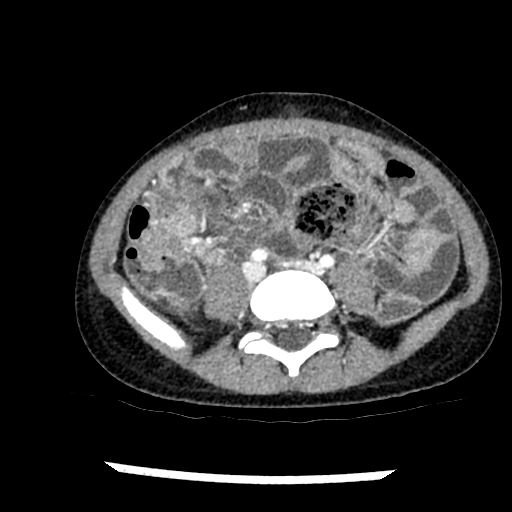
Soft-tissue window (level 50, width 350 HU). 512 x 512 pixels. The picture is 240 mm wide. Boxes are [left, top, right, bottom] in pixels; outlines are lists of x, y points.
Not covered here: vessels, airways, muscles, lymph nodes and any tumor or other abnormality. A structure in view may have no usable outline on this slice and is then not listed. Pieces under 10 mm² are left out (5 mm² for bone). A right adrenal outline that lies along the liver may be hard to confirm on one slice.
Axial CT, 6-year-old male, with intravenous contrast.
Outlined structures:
Large intestine: outline 158,227 166,228 174,236 182,250 202,272 203,293 186,311 176,311 144,296 132,286 125,274 122,256 126,243 139,241; outline 335,179 347,184 358,193 363,204 363,214 345,241 306,242 290,228 289,213 292,203 296,195 305,188; [374, 292, 421, 324]
Small intestine: outline 302,133 363,140 411,164 435,186 451,210 459,240 457,270 438,299 422,303 397,291 377,287 370,268 346,243 364,216 364,200 352,185 339,178 306,185 292,198 287,226 305,245 303,255 294,260 275,260 259,246 238,264 218,262 203,265 188,254 175,235 161,224 139,239 127,237 126,221 133,204 155,175 177,157 228,138
Bones: outline 123,288 126,288 146,309 172,328 184,344 180,347 170,346 155,337 143,327 130,314 125,306 124,301 122,299; outline 250,332 259,333 261,335 259,338 261,340 264,339 286,352 296,352 303,349 321,333 336,336 338,342 332,347 325,347 315,351 300,364 297,375 291,376 287,366 281,361 264,353 247,353 242,347 241,348 239,346 242,338; outline 291,270 307,272 318,278 332,296 333,306 325,313 311,319 263,320 259,318 250,305 255,287 264,278
Skin surface: outline 260,92 311,92 357,104 432,152 471,193 489,224 497,247 501,270 501,310 491,343 464,373 431,389 370,403 289,410 230,409 148,395 112,376 91,354 76,318 75,287 84,238 100,204 121,176 165,137 223,102